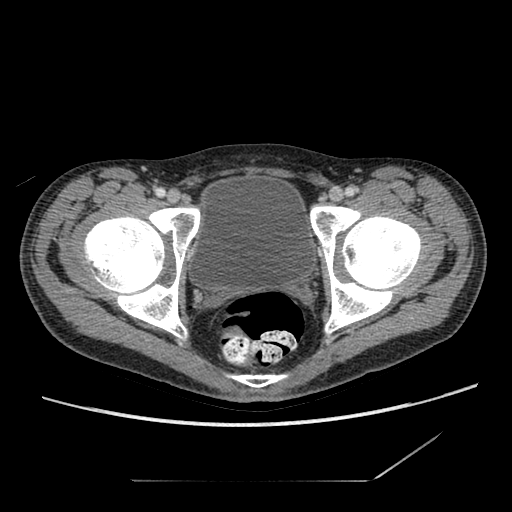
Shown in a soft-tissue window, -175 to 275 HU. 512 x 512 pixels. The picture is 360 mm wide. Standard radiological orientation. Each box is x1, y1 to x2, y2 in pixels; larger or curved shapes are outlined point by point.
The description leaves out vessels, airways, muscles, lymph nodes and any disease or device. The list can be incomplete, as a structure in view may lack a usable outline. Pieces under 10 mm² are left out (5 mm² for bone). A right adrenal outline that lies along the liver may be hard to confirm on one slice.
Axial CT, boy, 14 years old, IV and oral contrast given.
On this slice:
- Bladder: outline [242, 176, 283, 180, 299, 193, 316, 252, 315, 266, 308, 276, 273, 287, 231, 290, 203, 289, 191, 281, 189, 264, 203, 216, 203, 190, 214, 181]
- Rectum: outline [268, 289, 289, 294, 297, 301, 307, 322, 307, 337, 291, 355, 268, 368, 245, 370, 234, 367, 226, 362, 216, 345, 210, 328, 211, 318, 228, 301, 249, 292]
- Upper right femur: outline [121, 217, 134, 217, 144, 221, 156, 231, 163, 245, 162, 265, 157, 276, 146, 286, 127, 292, 116, 291, 100, 283, 85, 254, 85, 239, 90, 229, 99, 222]
- Upper left femur: outline [373, 217, 388, 218, 405, 224, 419, 237, 418, 254, 412, 269, 400, 282, 388, 287, 378, 288, 363, 284, 356, 280, 345, 266, 343, 245, 347, 235, 357, 224]
- Remaining bones: outline [178, 207, 196, 208, 200, 213, 198, 229, 186, 247, 179, 276, 177, 313, 186, 331, 185, 336, 179, 339, 169, 331, 129, 314, 117, 302, 117, 297, 122, 293, 130, 295, 133, 291, 143, 292, 155, 284, 169, 288, 174, 282, 176, 261, 172, 231, 163, 233, 150, 221, 149, 216, 164, 208]; outline [233, 375, 285, 375, 285, 377, 261, 387, 254, 387, 238, 381, 230, 376] with a hole [253, 378, 266, 379, 267, 381, 261, 384, 253, 384, 247, 381, 248, 379]; outline [316, 206, 340, 206, 360, 213, 358, 219, 344, 230, 340, 230, 335, 236, 332, 263, 335, 277, 341, 283, 353, 282, 367, 290, 391, 291, 392, 293, 389, 302, 379, 311, 329, 333, 325, 330, 332, 312, 329, 273, 324, 248, 310, 221, 310, 212]; x1=340 y1=257 x2=344 y2=265
- Body surface (skin): outline [230, 144, 283, 144, 338, 158, 405, 158, 431, 164, 449, 174, 467, 192, 477, 210, 487, 252, 481, 287, 461, 326, 443, 342, 396, 365, 321, 393, 264, 405, 229, 403, 189, 393, 93, 361, 63, 345, 46, 328, 34, 309, 20, 269, 22, 236, 40, 195, 59, 176, 83, 164, 121, 159, 163, 160]